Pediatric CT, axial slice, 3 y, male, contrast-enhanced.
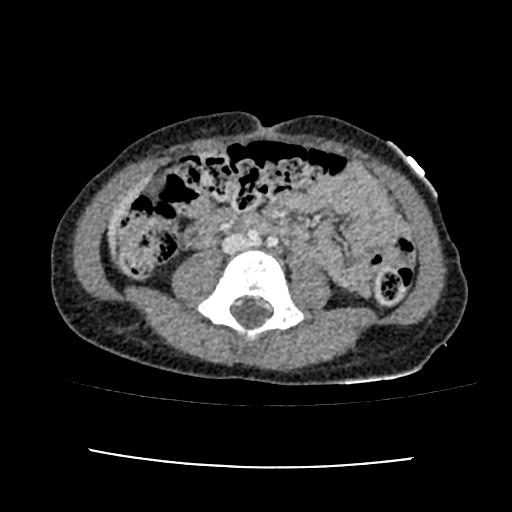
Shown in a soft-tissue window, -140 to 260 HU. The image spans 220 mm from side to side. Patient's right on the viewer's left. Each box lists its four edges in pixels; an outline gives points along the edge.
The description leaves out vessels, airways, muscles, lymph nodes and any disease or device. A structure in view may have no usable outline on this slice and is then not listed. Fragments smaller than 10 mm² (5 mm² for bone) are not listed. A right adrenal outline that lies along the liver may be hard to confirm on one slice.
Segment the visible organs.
The liver is at outline (148, 173) (150, 173) (150, 175) (120, 214) (117, 220) (115, 231) (115, 260) (113, 260) (110, 254) (108, 237) (108, 225) (110, 218) (115, 208) (127, 191) (139, 179); 1.4 cm². Large intestine: outline (244, 139) (303, 142) (339, 152) (347, 157) (348, 162) (339, 174) (315, 181) (304, 189) (283, 193) (246, 213) (238, 214) (229, 206) (220, 204) (194, 220) (183, 217) (178, 227) (178, 253) (160, 264) (148, 279) (135, 280) (125, 276) (118, 263) (117, 228) (120, 217) (135, 198) (141, 193) (150, 198) (157, 196) (166, 184) (162, 170) (182, 156) (214, 150) (226, 142); outline (401, 264) (406, 264) (413, 269) (412, 281) (405, 295) (396, 304) (390, 307) (386, 307) (380, 304) (374, 296) (374, 281) (376, 274) (381, 266) (394, 267); 28.6 cm². Gallbladder: left=144, top=175, right=164, bottom=195. Small intestine at outline (356, 160) (380, 183) (405, 221) (415, 247) (414, 265) (402, 262) (378, 266) (367, 298) (336, 285) (289, 244) (278, 237) (265, 236) (254, 227) (228, 233) (214, 247) (181, 249) (180, 232) (193, 222) (191, 212) (198, 203) (214, 202) (237, 216) (244, 216) (287, 193) (300, 193) (314, 184) (336, 178); 26.5 cm². The bones are at outline (247, 251) (263, 252) (278, 263) (290, 299) (303, 315) (294, 325) (284, 329) (266, 329) (253, 337) (248, 335) (249, 330) (260, 328) (274, 313) (272, 305) (261, 296) (245, 294) (237, 297) (229, 306) (231, 315) (243, 331) (214, 323) (198, 309) (198, 306) (214, 292) (228, 264) (236, 256). Skin surface at outline (221, 112) (240, 112) (269, 124) (311, 115) (336, 118) (392, 143) (421, 168) (437, 196) (466, 282) (466, 302) (457, 326) (421, 367) (394, 379) (350, 385) (277, 385) (202, 378) (125, 359) (88, 342) (67, 324) (54, 300) (50, 262) (56, 229) (72, 201) (96, 174) (143, 136) (181, 120).